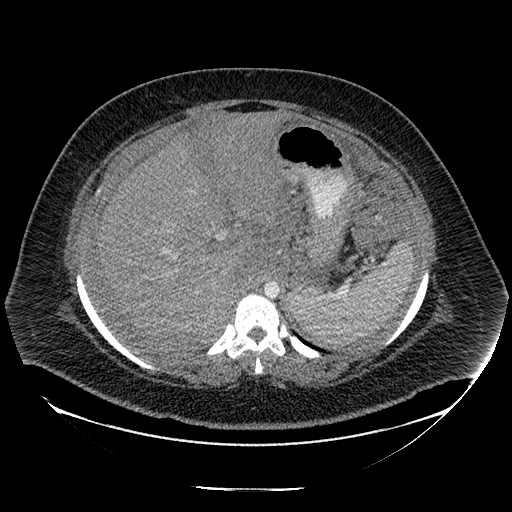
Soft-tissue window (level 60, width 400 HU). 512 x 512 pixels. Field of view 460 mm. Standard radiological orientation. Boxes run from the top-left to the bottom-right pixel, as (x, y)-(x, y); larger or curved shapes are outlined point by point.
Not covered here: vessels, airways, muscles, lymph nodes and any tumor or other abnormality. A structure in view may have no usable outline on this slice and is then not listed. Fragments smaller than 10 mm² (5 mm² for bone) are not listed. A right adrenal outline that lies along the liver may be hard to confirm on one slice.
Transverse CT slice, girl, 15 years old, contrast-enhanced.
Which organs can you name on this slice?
Spinal canal, liver, spleen and stomach.
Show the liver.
Outline (268, 111) (276, 111) (292, 119) (279, 126) (272, 136) (279, 178) (275, 209) (280, 245) (278, 264) (270, 276) (247, 285) (240, 292) (230, 305) (222, 326) (209, 340) (171, 359) (151, 357) (139, 345) (118, 312) (105, 280) (96, 243) (101, 215) (115, 190) (134, 169) (198, 119) (216, 112).
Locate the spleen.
Outline (402, 240) (410, 244) (414, 257) (410, 284) (390, 318) (371, 335) (350, 343) (323, 341) (305, 331) (288, 311) (286, 295) (301, 286) (337, 293) (349, 292) (374, 271) (391, 248).
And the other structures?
Spinal canal: outline (255, 327) (260, 327) (265, 331) (265, 335) (261, 340) (253, 340) (248, 335) (248, 332)
Stomach: outline (297, 123) (316, 126) (335, 138) (348, 154) (359, 185) (358, 199) (344, 233) (330, 259) (318, 268) (312, 266) (307, 255) (310, 216) (303, 187) (299, 182) (285, 183) (274, 148) (276, 133)
Bones: outline (79, 276) (84, 285) (88, 298) (96, 311) (96, 314) (106, 328) (124, 348) (135, 357) (151, 366) (151, 368) (144, 367) (138, 364) (119, 351) (98, 330) (87, 313) (78, 292) (77, 278); outline (249, 295) (261, 296) (273, 304) (278, 314) (279, 323) (276, 328) (279, 332) (284, 325) (288, 334) (280, 338) (284, 347) (283, 354) (279, 355) (269, 347) (262, 351) (246, 349) (233, 358) (226, 349) (219, 353) (209, 354) (208, 351) (224, 333) (226, 326) (229, 324) (234, 325) (236, 308) (239, 302) with a hole (255, 325) (261, 326) (267, 332) (257, 345) (246, 335); (255, 358)-(262, 373); outline (291, 337) (295, 337) (305, 346) (317, 352) (318, 356) (308, 357) (300, 353) (293, 346) (290, 339); outline (425, 274) (427, 274) (428, 276) (426, 291) (417, 312) (404, 329) (395, 338) (387, 343) (404, 319)
Skin surface: outline (208, 68) (290, 68) (336, 76) (386, 99) (414, 123) (458, 187) (508, 293) (492, 355) (473, 382) (447, 383) (380, 411) (329, 425) (273, 431) (229, 431) (192, 427) (173, 419) (154, 419) (128, 411) (23, 360) (11, 330) (5, 299) (31, 212) (62, 149) (91, 113) (120, 93) (163, 76)